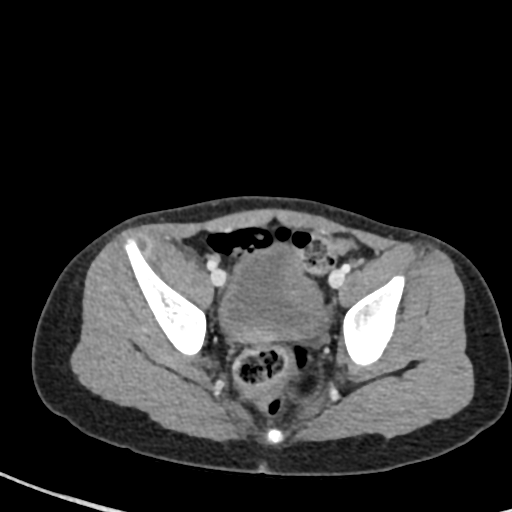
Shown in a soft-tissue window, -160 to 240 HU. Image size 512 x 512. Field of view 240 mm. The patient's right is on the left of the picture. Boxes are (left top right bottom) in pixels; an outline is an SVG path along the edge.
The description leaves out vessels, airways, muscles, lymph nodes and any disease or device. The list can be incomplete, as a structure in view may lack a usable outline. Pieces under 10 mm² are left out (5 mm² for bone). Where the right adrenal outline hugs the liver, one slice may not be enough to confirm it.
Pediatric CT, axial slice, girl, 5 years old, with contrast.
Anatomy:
- Small intestine: outline M277 224L290 229L288 243L274 242L269 247L246 256L232 269H228L224 265L221 256L211 250L205 241L206 235L211 231H226L246 226L269 227Z
- Large intestine: outline M296 229L311 230L326 237L350 236L357 243L354 250L338 255L335 266L325 273L316 275L308 272L305 274L321 291L322 299L318 308L299 301L292 290L291 273L302 259L300 251L290 242L291 233Z
- Urinary bladder: outline M275 244L292 248L299 254L289 273L290 290L298 303L320 314L319 325L302 336L263 330L241 336L225 333L219 322V308L232 274L246 258Z
- Rectum: outline M286 343L305 346L311 358L303 371L288 382L282 413L277 417L268 418L237 390L232 378V366L238 355L252 346Z
- Uterus and cervix: (245 333 278 342)
- Bones: outline M129 240L135 243L146 263L166 285L203 313L205 317L204 338L201 347L194 354H185L180 351L156 319L128 256L125 247Z; (268 430 280 441); outline M395 276L403 278V288L396 308L394 327L390 338L376 360L365 365L358 364L351 358L345 344L344 318L356 303L384 286Z
- Skin surface: outline M243 195L295 197L330 204L428 234L459 251L485 281L510 339V408L483 432L442 456L380 475L340 479L231 475L160 463L98 443L49 409L34 384L32 345L44 304L72 258L95 238L134 216Z